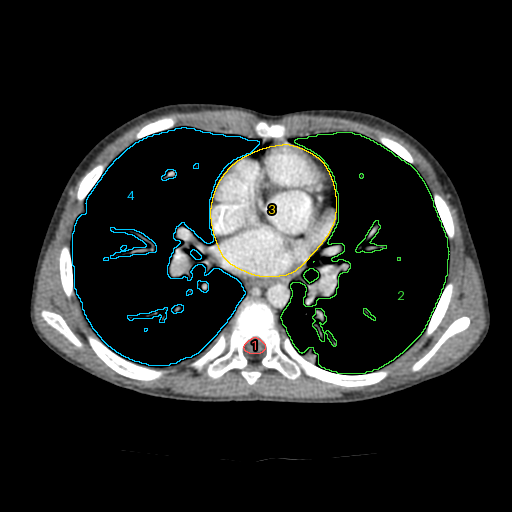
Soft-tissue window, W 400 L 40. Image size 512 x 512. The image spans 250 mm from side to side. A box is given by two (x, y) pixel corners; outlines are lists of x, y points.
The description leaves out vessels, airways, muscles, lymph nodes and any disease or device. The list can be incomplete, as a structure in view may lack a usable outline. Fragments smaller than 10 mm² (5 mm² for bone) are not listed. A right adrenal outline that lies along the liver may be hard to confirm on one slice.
Axial CT, 8 y, girl, IV contrast given.
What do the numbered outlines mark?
1: spinal canal
2: left lung
3: heart
4: right lung
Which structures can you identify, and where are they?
| Organ or tissue | Where |
|---|---|
| Right lung | outline (181, 127) (259, 141) (250, 153) (229, 163) (215, 181) (209, 200) (209, 227) (213, 241) (204, 242) (182, 222) (173, 234) (180, 243) (173, 249) (167, 266) (171, 278) (185, 276) (188, 280) (192, 276) (190, 271) (197, 264) (205, 267) (205, 275) (213, 268) (219, 268) (236, 278) (245, 294) (227, 322) (198, 353) (169, 365) (148, 365) (129, 359) (108, 346) (86, 318) (74, 288) (72, 233) (77, 218) (86, 212) (88, 195) (116, 158) (147, 136) with a hole (168, 169) (176, 174) (163, 180) (161, 177) with a hole (111, 227) (142, 233) (155, 244) (156, 250) (111, 258) (116, 252) (146, 246) (134, 235) (114, 232) with a hole (165, 307) (163, 322) (159, 321) (160, 314) (131, 320) (127, 317); (190, 249)-(201, 259); 66.2 cm² |
| Heart | outline (282, 144) (302, 148) (324, 163) (335, 189) (335, 219) (322, 243) (295, 271) (279, 276) (259, 276) (235, 267) (222, 256) (212, 230) (211, 202) (219, 180) (232, 164) (254, 151); 31.3 cm² |
| Spinal canal | (243, 337)-(265, 353) |
| Esophagus | (248, 278)-(273, 289) |
| Left lung | outline (336, 132) (352, 132) (369, 138) (417, 171) (431, 195) (449, 251) (443, 288) (421, 334) (393, 360) (365, 373) (337, 373) (321, 367) (312, 347) (302, 353) (298, 351) (280, 318) (290, 301) (292, 282) (305, 285) (303, 303) (311, 306) (318, 298) (333, 296) (339, 274) (350, 267) (342, 259) (331, 260) (344, 250) (344, 246) (327, 243) (338, 221) (334, 177) (318, 155) (294, 142) (297, 138) with a hole (376, 220) (380, 227) (369, 242) (386, 247) (357, 252) (357, 246) with a hole (316, 308) (320, 308) (326, 317) (320, 324) (323, 341) (312, 325); (303, 268)-(318, 283); 58.7 cm² |
| Bones | outline (43, 312) (50, 312) (59, 315) (70, 331) (79, 341) (80, 345) (77, 346) (63, 333) (48, 323) (42, 315); outline (64, 249) (66, 249) (69, 254) (72, 273) (72, 285) (71, 290) (68, 294) (63, 288) (60, 276) (60, 256); (77, 166)-(102, 198); outline (92, 340) (99, 342) (118, 357) (132, 364) (148, 369) (154, 372) (156, 375) (150, 380) (140, 380) (118, 373) (98, 356) (92, 347); (138, 119)-(173, 137); outline (221, 337) (223, 337) (225, 342) (225, 345) (221, 352) (200, 366) (198, 362) (217, 343); outline (258, 304) (266, 306) (271, 312) (272, 328) (279, 337) (279, 349) (289, 360) (293, 358) (285, 347) (284, 342) (287, 339) (301, 357) (322, 370) (346, 376) (382, 373) (383, 377) (367, 385) (342, 386) (309, 375) (297, 361) (299, 374) (292, 379) (278, 369) (262, 363) (267, 348) (265, 342) (257, 335) (253, 335) (242, 346) (242, 353) (246, 359) (243, 367) (233, 367) (218, 377) (212, 377) (208, 373) (208, 368) (230, 351) (231, 336) (237, 329) (241, 314); (242, 372)-(260, 384); (256, 122)-(284, 137); (382, 138)-(412, 161); outline (461, 317) (466, 317) (469, 319) (468, 326) (460, 332) (455, 333) (447, 338) (434, 354) (420, 368) (415, 370) (413, 368) (414, 365) (433, 348) (447, 329) (457, 319); outline (449, 285) (452, 287) (452, 293) (450, 296) (448, 306) (441, 321) (436, 328) (430, 332) (428, 330) (432, 316) (443, 292); (435, 196)-(454, 235) |
| Skin surface | outline (185, 103) (231, 105) (272, 114) (305, 110) (354, 111) (385, 120) (419, 142) (439, 163) (458, 195) (481, 267) (489, 321) (476, 349) (449, 371) (416, 385) (379, 397) (336, 403) (190, 401) (158, 397) (105, 381) (55, 353) (34, 328) (30, 300) (42, 242) (66, 184) (88, 152) (108, 134) (148, 111) |